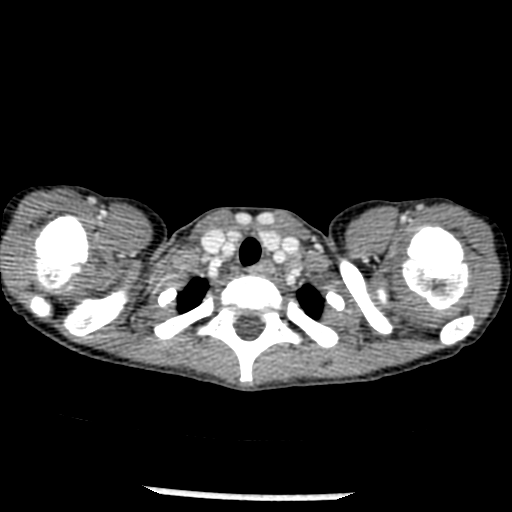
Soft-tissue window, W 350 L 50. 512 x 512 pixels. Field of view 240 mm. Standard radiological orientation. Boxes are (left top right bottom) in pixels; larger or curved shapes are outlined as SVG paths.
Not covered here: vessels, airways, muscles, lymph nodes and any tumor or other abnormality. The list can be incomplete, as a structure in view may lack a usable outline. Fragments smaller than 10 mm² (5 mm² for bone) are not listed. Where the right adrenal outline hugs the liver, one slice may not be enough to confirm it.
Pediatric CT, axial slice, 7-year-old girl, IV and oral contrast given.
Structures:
Right lung at (178 278 207 311). Spinal canal at (235 313 263 340). Esophagus: (251 259 274 274). Left lung: (297 285 322 317). Bones at (30 296 49 315); outline M63 216L73 217L81 225L88 246L87 257L85 261L73 264L78 266L79 270L73 272L66 281L58 287H47L38 278L36 261L39 258L36 253L35 243L49 223Z; outline M117 292L123 293L125 301L117 315L109 322L83 336L71 333L65 326L66 319L84 300L102 299Z; outline M209 297L212 299L213 307L208 315L193 321L170 338L161 339L156 335L154 329L157 325L163 323L170 318L189 312L198 307Z; (158 287 176 306); outline M224 308L234 312L232 327L236 335L244 341H253L262 333L266 326L263 315L268 312H275L286 327L299 338V341L297 343L278 342L267 347L253 360L251 380L241 381L240 364L236 353L221 339L198 332Z; (221 276 281 309); outline M291 301L309 318L331 329L336 334L337 341L330 347L321 346L301 327L291 320L287 314L288 304Z; (326 291 344 310); outline M343 261L350 263L361 274L365 284L366 292L370 300L391 326V330L388 333H382L370 324L350 293L343 280L340 270V265Z; outline M428 226L441 228L459 243L463 253L461 263L467 267V284L463 293L455 302L443 309L435 308L424 296L411 289L403 275V265L410 259L407 252L412 238L423 227Z; (440 316 473 344). Skin surface: outline M41 185L79 186L136 200L173 225L184 224L216 208L231 206L278 208L321 225L346 208L365 201L442 198L485 215L500 229L510 243V293L483 333L459 352L416 369L371 381L244 391L113 364L74 352L48 338L26 322L1 296V212L18 193Z.